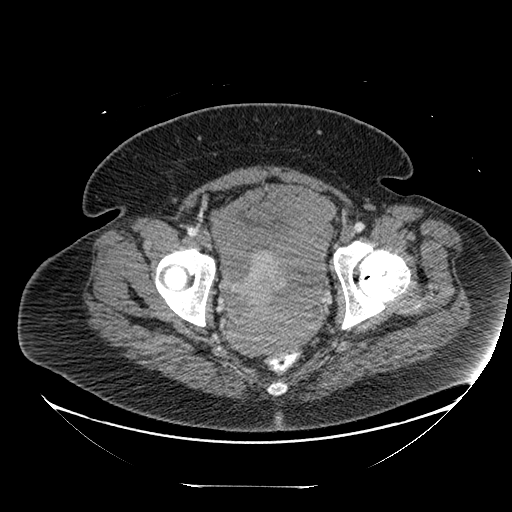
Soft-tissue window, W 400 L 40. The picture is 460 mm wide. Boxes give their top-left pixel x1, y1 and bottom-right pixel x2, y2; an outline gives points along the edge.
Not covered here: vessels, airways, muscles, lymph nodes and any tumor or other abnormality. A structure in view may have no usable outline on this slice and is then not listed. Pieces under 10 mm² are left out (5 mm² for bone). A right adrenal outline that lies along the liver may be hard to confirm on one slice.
Pediatric CT, axial slice, girl aged 15, contrast-enhanced.
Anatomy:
| Label | Position |
|---|---|
| Rectum | x1=263 y1=348 x2=302 y2=373; 5.5 cm² |
| Uterus and cervix | x1=241 y1=250 x2=288 y2=302; 14.4 cm² |
| Right femoral head | x1=163 y1=266 x2=187 y2=289; 3.6 cm² |
| Left femoral head | x1=357 y1=251 x2=410 y2=301; 16.3 cm² |
| Other bones | outline [189, 249, 194, 249, 211, 258, 215, 267, 214, 278, 206, 299, 204, 325, 197, 325, 174, 311, 158, 291, 155, 283, 159, 262, 173, 252] with a hole [174, 265, 182, 267, 188, 277, 186, 285, 179, 290, 170, 289, 162, 279, 164, 272]; outline [356, 241, 368, 244, 374, 250, 364, 257, 357, 267, 358, 284, 366, 294, 382, 301, 384, 308, 375, 315, 350, 327, 343, 328, 342, 324, 346, 310, 346, 302, 342, 284, 334, 267, 333, 258, 339, 248, 346, 247] |
| Skin surface | outline [250, 102, 323, 107, 383, 131, 404, 149, 412, 164, 408, 177, 389, 183, 395, 191, 423, 196, 469, 216, 511, 255, 511, 287, 500, 332, 489, 361, 471, 385, 331, 431, 285, 437, 278, 436, 293, 434, 224, 434, 274, 436, 229, 437, 172, 427, 123, 411, 75, 387, 24, 355, 17, 336, 17, 315, 27, 282, 49, 257, 108, 219, 106, 215, 92, 217, 82, 206, 86, 183, 96, 167, 122, 142, 145, 128, 202, 108] |